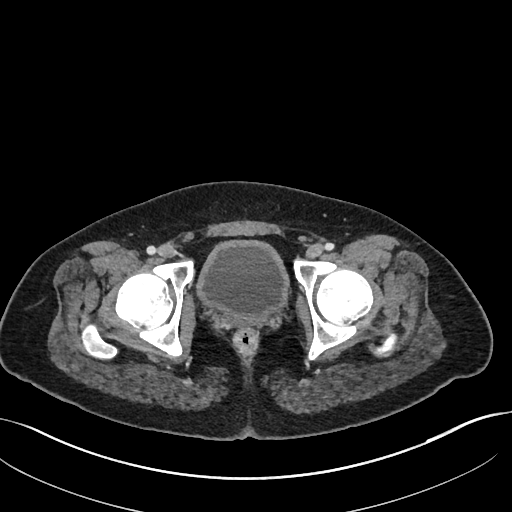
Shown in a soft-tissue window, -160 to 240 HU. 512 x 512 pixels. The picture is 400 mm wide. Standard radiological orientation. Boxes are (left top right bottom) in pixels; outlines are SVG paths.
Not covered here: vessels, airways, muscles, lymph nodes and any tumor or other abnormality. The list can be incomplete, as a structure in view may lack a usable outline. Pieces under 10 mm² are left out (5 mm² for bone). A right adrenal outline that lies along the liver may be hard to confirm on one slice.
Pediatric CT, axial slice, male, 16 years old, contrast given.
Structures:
- Bladder: outline M231 240H260L276 251L288 279L287 300L280 309L262 317L242 319L220 313L199 298L198 278L208 256L217 244Z
- Rectum: (232 328 256 354)
- Head of the right femur: outline M89 324H92L94 326L98 336L104 342L113 346L116 349L114 355L111 357H98L88 352L82 341L81 333Z; (116 273 172 330)
- Head of the left femur: (317 270 372 326); outline M392 334L395 335V345L393 350L389 354L383 357H378L369 350V346L371 344L380 346Z
- Remaining bones: outline M183 261H191L193 263V274L191 280L183 287L181 294L182 301L177 336L182 351L179 355L173 356L146 341L140 337L139 334L142 331H151L160 325L168 324L176 307V293L172 281L168 277L163 280L154 273L153 269L159 265Z; outline M296 260L326 261L335 264L336 268L328 275L325 273L316 276L311 293L312 305L323 322L329 321L341 327L355 326L356 329L355 333L350 337L325 349L313 359L309 357V351L313 339L314 324L306 290L295 275L294 262Z
- Body surface (skin): outline M230 180L276 184L351 202L374 210L414 232L453 265L483 309L493 339L487 364L478 373L456 379L390 417L335 433L283 441L255 438L207 441L129 427L61 401L1 367V312L28 268L41 254L93 222L125 208L180 188Z